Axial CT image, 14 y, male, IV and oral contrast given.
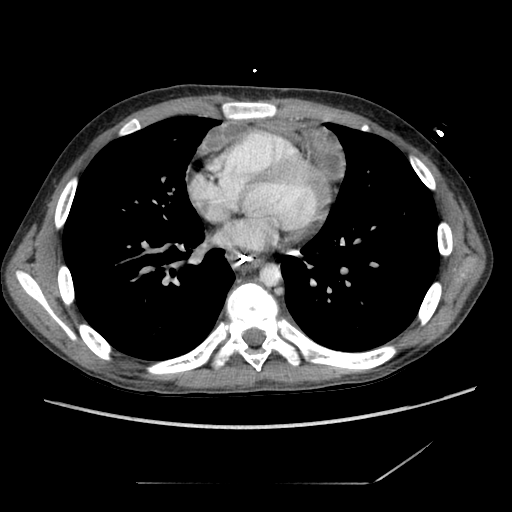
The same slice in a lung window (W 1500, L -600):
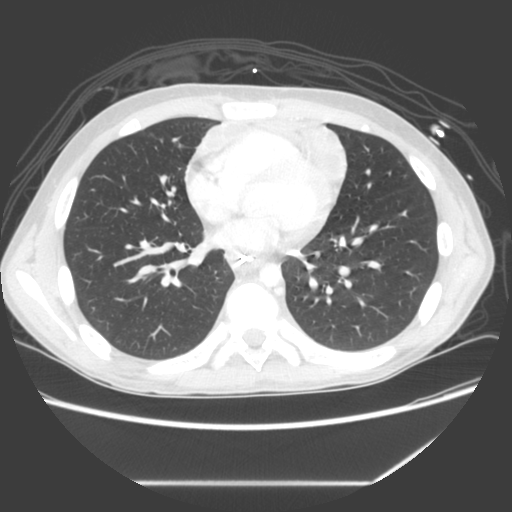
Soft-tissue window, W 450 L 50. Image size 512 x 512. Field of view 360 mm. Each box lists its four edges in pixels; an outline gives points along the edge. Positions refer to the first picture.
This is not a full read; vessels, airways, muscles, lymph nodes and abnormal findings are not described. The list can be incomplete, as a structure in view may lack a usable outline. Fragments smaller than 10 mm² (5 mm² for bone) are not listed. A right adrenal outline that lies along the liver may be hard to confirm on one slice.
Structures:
| Organ or tissue | Where |
|---|---|
| Right lung | outline (181, 116) (209, 118) (217, 123) (206, 131) (195, 148) (183, 177) (189, 203) (203, 226) (203, 238) (189, 248) (190, 253) (185, 259) (159, 266) (163, 272) (161, 284) (179, 287) (182, 284) (178, 278) (181, 268) (189, 264) (197, 266) (211, 250) (218, 249) (223, 251) (234, 278) (213, 326) (193, 348) (166, 359) (144, 359) (117, 349) (88, 322) (76, 300) (74, 280) (64, 257) (62, 240) (78, 184) (94, 157) (114, 140) with a hole (172, 186) (176, 190) (169, 196) (166, 192) with a hole (143, 239) (153, 247) (167, 241) (183, 242) (187, 251) (180, 252) (172, 247) (162, 254) (146, 254) (114, 265) (121, 259) (137, 255) with a hole (143, 265) (157, 267) (154, 272) (129, 282) |
| Heart | outline (253, 128) (269, 130) (286, 138) (330, 183) (328, 199) (311, 228) (296, 238) (280, 238) (276, 247) (264, 251) (214, 245) (211, 240) (218, 224) (196, 209) (188, 192) (189, 178) (195, 168) |
| Thymus | outline (227, 121) (297, 121) (325, 128) (337, 140) (343, 150) (343, 174) (337, 179) (329, 179) (322, 168) (307, 156) (298, 143) (275, 129) (265, 126) (253, 125) (221, 147) (208, 153) (199, 153) (198, 148) (210, 131) |
| Esophagus | left=229, top=250, right=261, bottom=274 |
| Spinal canal | left=243, top=329, right=263, bottom=344 |
| Left lung | outline (329, 124) (374, 134) (390, 142) (429, 191) (437, 214) (437, 270) (417, 312) (394, 337) (357, 351) (333, 349) (315, 341) (292, 316) (286, 304) (286, 283) (282, 276) (282, 262) (286, 256) (297, 258) (310, 272) (315, 267) (306, 260) (302, 249) (326, 222) (346, 175) (346, 152) with a hole (341, 235) (346, 239) (344, 246) (337, 243) with a hole (355, 237) (360, 237) (362, 242) (353, 246) (351, 242) with a hole (372, 260) (380, 267) (371, 268) (367, 263) with a hole (341, 265) (350, 269) (343, 278) (337, 271) with a hole (310, 276) (318, 282) (315, 288) (309, 286) with a hole (344, 279) (352, 283) (349, 288) (343, 283) with a hole (327, 285) (333, 291) (330, 294) (325, 293) |
| Skeleton | outline (17, 272) (23, 272) (35, 281) (53, 313) (72, 332) (75, 336) (74, 339) (72, 339) (47, 310) (23, 288) (17, 277); outline (69, 175) (75, 176) (77, 178) (77, 182) (67, 216) (63, 223) (58, 227) (55, 223) (56, 206) (59, 197) (66, 186) (66, 178); left=58, top=267, right=73, bottom=304; outline (81, 325) (88, 326) (105, 340) (110, 348) (108, 352) (108, 359) (101, 358) (87, 346) (80, 334) (79, 328); left=120, top=119, right=139, bottom=134; outline (247, 283) (271, 296) (277, 308) (277, 322) (286, 321) (319, 346) (343, 353) (364, 353) (391, 347) (394, 353) (376, 366) (359, 370) (315, 363) (312, 360) (318, 354) (316, 352) (311, 350) (304, 355) (278, 328) (277, 335) (295, 349) (299, 358) (297, 365) (273, 348) (259, 371) (237, 351) (222, 366) (217, 366) (215, 356) (231, 337) (227, 330) (225, 337) (202, 364) (173, 373) (158, 374) (149, 370) (158, 363) (189, 353) (220, 324) (229, 325) (232, 320) (228, 312) (228, 299) (234, 290) with a hole (253, 326) (265, 332) (263, 353) (248, 354) (244, 351) (247, 345) (241, 334); left=222, top=102, right=275, bottom=120; outline (410, 159) (419, 160) (428, 169) (435, 183) (435, 186) (433, 188) (429, 187) (422, 181) (415, 171); outline (435, 283) (439, 284) (441, 287) (440, 297) (433, 313) (429, 319) (423, 324) (419, 316) (420, 307) (427, 292); left=438, top=223, right=452, bottom=254 |
| Outer skin contour | outline (184, 84) (342, 92) (385, 108) (430, 138) (468, 187) (491, 246) (492, 264) (487, 282) (458, 327) (420, 359) (389, 377) (372, 383) (336, 385) (306, 392) (168, 396) (124, 391) (79, 372) (43, 345) (20, 322) (1, 293) (1, 258) (53, 165) (90, 121) (114, 104) (137, 94) |